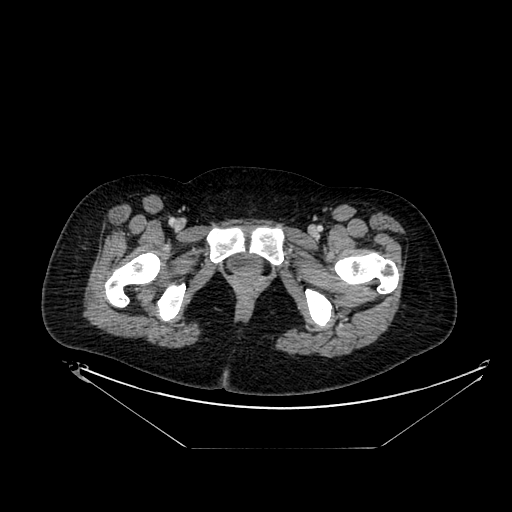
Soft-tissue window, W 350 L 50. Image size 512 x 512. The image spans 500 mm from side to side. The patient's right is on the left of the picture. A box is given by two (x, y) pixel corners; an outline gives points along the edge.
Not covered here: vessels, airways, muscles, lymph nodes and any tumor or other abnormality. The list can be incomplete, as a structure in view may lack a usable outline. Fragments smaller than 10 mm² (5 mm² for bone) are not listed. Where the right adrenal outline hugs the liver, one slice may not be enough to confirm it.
Transverse CT slice, girl, 16 years old, with intravenous and oral contrast.
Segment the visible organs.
- Bladder: (227, 254)-(263, 275)
- Rectum: (235, 292)-(254, 322)
- Uterus with cervix: (230, 274)-(265, 291)
- Upper right femur: outline (145, 253) (152, 253) (158, 258) (159, 270) (157, 274) (151, 280) (145, 283) (127, 283) (124, 285) (122, 291) (129, 301) (123, 307) (114, 305) (107, 296) (105, 288) (106, 282) (119, 269) (136, 257)
- Upper left femur: (335, 254)-(397, 293)
- Remaining bones: (158, 284)-(185, 320); (207, 228)-(243, 262); (250, 228)-(283, 264); (305, 289)-(331, 326)
- Body surface (skin): outline (224, 166) (285, 170) (326, 186) (376, 188) (409, 201) (433, 229) (451, 273) (457, 315) (447, 338) (434, 348) (375, 377) (342, 389) (303, 397) (247, 397) (221, 389) (183, 387) (57, 342) (42, 319) (42, 284) (56, 241) (76, 205) (97, 186) (123, 176) (155, 174) (186, 181)